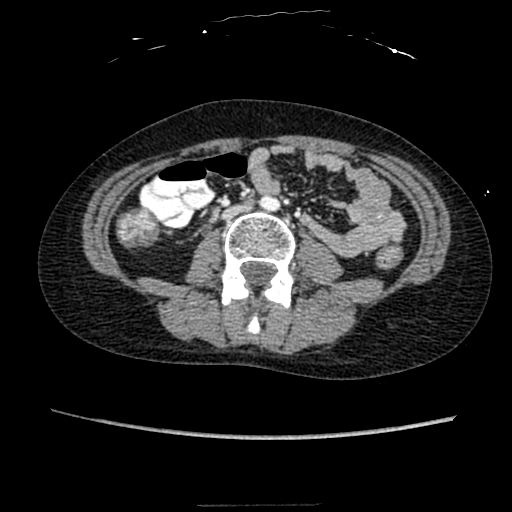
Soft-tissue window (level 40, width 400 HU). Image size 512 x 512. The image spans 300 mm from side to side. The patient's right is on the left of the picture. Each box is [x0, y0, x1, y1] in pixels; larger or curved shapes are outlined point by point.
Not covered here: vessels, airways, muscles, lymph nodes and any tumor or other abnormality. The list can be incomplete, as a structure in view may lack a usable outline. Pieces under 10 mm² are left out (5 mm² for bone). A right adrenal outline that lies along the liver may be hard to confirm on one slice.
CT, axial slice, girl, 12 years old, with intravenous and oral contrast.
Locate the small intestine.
Outline 274,144 295,148 292,153 271,153 265,161 268,171 280,185 280,191 276,194 261,196 248,174 231,180 214,174 207,180 215,193 214,197 197,209 183,228 163,225 140,203 142,187 170,164 235,151 249,154 255,148; outline 306,151 335,154 345,158 355,168 370,168 386,181 391,192 389,205 402,214 406,223 401,238 371,251 341,256 311,233 303,224 305,218 318,222 336,234 354,228 356,225 346,211 331,206 329,202 342,201 349,204 360,194 355,181 346,177 343,167 336,172 322,165 308,169 304,156; 38.0 cm².
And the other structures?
- Large intestine: [116, 207, 159, 247]; [375, 245, 403, 268]; 6.7 cm²
- Bones: outline 257,212 282,221 293,238 293,254 287,265 291,288 289,304 286,307 265,294 277,273 276,266 258,259 245,261 240,266 247,294 225,304 222,301 223,275 226,269 225,235 237,219; [249, 319, 259, 333]
- Skin surface: outline 232,98 297,102 368,120 414,144 463,189 485,228 493,270 481,316 454,349 426,365 393,375 332,381 241,364 182,365 125,357 83,341 56,318 40,287 38,249 48,217 64,191 89,164 137,130 181,110